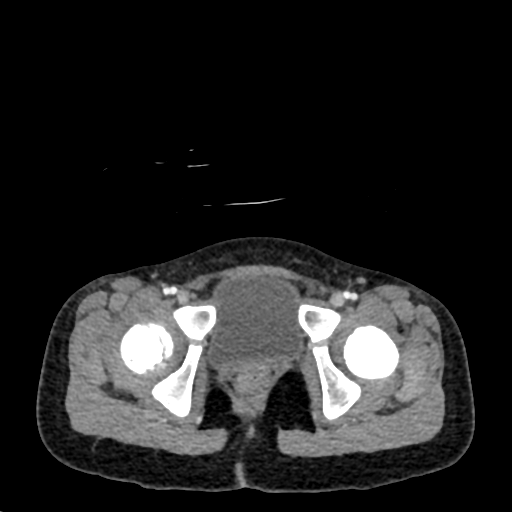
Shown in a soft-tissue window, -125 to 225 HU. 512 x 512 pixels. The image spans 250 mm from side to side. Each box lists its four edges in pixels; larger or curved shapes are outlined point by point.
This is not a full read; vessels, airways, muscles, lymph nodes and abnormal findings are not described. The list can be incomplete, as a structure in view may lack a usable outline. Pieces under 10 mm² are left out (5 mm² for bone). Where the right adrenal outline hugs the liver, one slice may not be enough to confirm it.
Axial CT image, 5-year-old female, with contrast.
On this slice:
Right femoral head: left=121, top=324, right=172, bottom=372. The urinary bladder is at outline (243, 275) (277, 278) (297, 290) (296, 318) (302, 347) (295, 358) (254, 359) (225, 367) (216, 367) (209, 361) (208, 349) (217, 319) (215, 288) (224, 280). The rectum is at left=235, top=371, right=268, bottom=404. The uterus and cervix are at left=239, top=361, right=266, bottom=371. Left femoral head at left=344, top=327, right=398, bottom=377. Other bones: outline (191, 344) (201, 346) (201, 351) (193, 376) (189, 410) (186, 415) (179, 416) (156, 399) (152, 390) (158, 383) (182, 366) (188, 352) (188, 348); left=173, top=305, right=215, bottom=339; left=298, top=304, right=340, bottom=342; outline (321, 346) (326, 346) (329, 358) (333, 365) (360, 388) (359, 397) (346, 411) (332, 419) (327, 418) (323, 412) (323, 394) (320, 374) (313, 353) (315, 347). Skin surface: outline (251, 236) (293, 240) (342, 260) (390, 274) (421, 288) (445, 306) (463, 339) (474, 403) (472, 437) (464, 453) (454, 463) (427, 475) (363, 490) (311, 494) (253, 490) (198, 493) (149, 489) (84, 473) (62, 463) (47, 449) (38, 430) (36, 396) (50, 329) (67, 299) (101, 276) (163, 262) (223, 240).